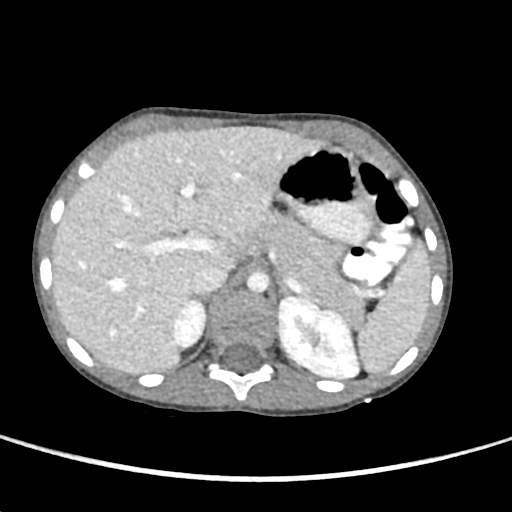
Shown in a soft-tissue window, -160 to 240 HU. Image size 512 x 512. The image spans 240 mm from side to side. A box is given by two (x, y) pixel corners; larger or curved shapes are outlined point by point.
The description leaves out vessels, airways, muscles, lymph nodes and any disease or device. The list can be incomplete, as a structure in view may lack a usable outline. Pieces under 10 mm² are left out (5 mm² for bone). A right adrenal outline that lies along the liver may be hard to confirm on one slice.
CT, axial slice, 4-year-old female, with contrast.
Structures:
[{"structure": "spinal canal", "location": ["outline (237, 344) (248, 346) (254, 351) (253, 364) (246, 371) (235, 371) (230, 368) (227, 363) (227, 355) (229, 349)"]},
{"structure": "liver", "location": ["outline (244, 126) (278, 129) (324, 143) (293, 156) (284, 164) (259, 224) (235, 267) (225, 271) (207, 265) (194, 275) (191, 294) (176, 312) (169, 331) (170, 342) (179, 352) (176, 366) (148, 373) (129, 373) (105, 365) (67, 329) (60, 319) (54, 298) (53, 245) (70, 199) (119, 147) (131, 140) (163, 131)"]},
{"structure": "spleen", "location": ["outline (420, 238) (425, 246) (429, 272) (429, 295) (423, 322) (412, 342) (388, 367) (370, 372) (364, 367) (360, 356) (358, 333)"]},
{"structure": "stomach", "location": ["outline (323, 146) (340, 147) (353, 160) (373, 219) (370, 233) (361, 241) (345, 243) (328, 239) (288, 212) (276, 199) (276, 187) (287, 164)"]},
{"structure": "pancreas", "location": ["outline (273, 219) (290, 220) (304, 227) (307, 231) (304, 250) (311, 262) (322, 272) (344, 281) (355, 290) (363, 305) (363, 319) (356, 329) (339, 310) (313, 299) (298, 279) (281, 270) (276, 245) (262, 235) (264, 224)"]},
{"structure": "small intestine", "location": ["outline (312, 236) (317, 236) (324, 240) (342, 244) (345, 246) (337, 262) (336, 271) (326, 271) (314, 262) (307, 250) (308, 241)"]},
{"structure": "large intestine", "location": ["outline (358, 158) (375, 164) (392, 177) (414, 220) (413, 241) (409, 250) (380, 281) (370, 286) (350, 280) (339, 268) (346, 250) (351, 245) (366, 241) (375, 228) (372, 208) (356, 164)"]},
{"structure": "right kidney", "location": ["outline (192, 300) (200, 303) (204, 309) (205, 321) (203, 330) (198, 339) (192, 344) (186, 347) (178, 347) (172, 341) (173, 325) (182, 307) (187, 302)"]},
{"structure": "left kidney", "location": ["outline (292, 296) (309, 300) (320, 310) (333, 310) (342, 317) (359, 363) (359, 372) (355, 376) (335, 379) (318, 375) (301, 366) (284, 351) (279, 338) (279, 304) (283, 298)"]},
{"structure": "bones", "location": ["(40, 258)-(52, 288)", "(51, 200)-(64, 222)", "(67, 338)-(92, 366)", "(78, 163)-(94, 178)", "(139, 374)-(163, 386)", "outline (212, 364) (216, 364) (219, 369) (233, 372) (238, 376) (244, 376) (249, 373) (258, 371) (264, 365) (269, 366) (272, 371) (269, 374) (270, 378) (268, 380) (253, 384) (247, 390) (245, 397) (240, 400) (236, 397) (234, 391) (228, 384) (221, 380) (210, 377) (210, 365)", "(317, 380)-(343, 392)", "(390, 347)-(417, 374)", "(399, 180)-(418, 205)", "(425, 228)-(436, 250)", "(431, 276)-(442, 303)"]},
{"structure": "skin surface", "location": ["outline (159, 106) (253, 113) (336, 114) (367, 124) (393, 146) (435, 204) (445, 227) (452, 263) (451, 296) (443, 327) (429, 355) (407, 381) (373, 400) (321, 415) (272, 417) (245, 413) (196, 413) (125, 399) (96, 385) (69, 363) (46, 327) (35, 294) (32, 246) (38, 216) (60, 174) (90, 141) (126, 114)"]}]